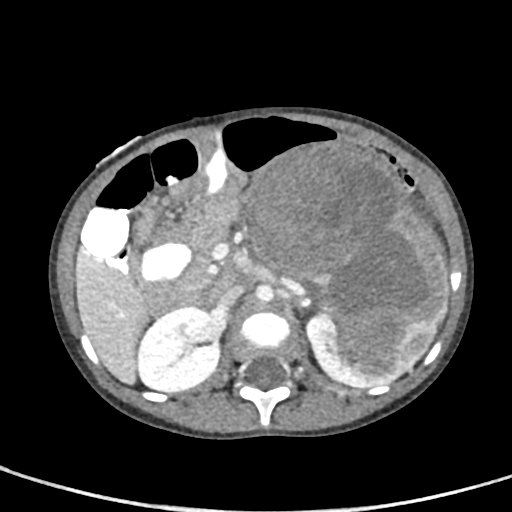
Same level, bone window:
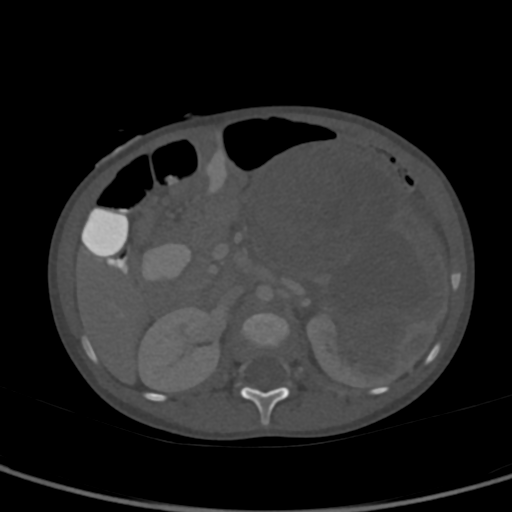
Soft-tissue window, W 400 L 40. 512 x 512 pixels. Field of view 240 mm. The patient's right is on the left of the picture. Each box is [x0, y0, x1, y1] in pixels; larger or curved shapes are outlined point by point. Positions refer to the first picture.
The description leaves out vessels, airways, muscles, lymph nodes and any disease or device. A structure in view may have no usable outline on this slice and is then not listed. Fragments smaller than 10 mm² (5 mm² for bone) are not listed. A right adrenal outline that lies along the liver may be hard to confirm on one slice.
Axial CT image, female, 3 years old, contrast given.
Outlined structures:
| Label | Position |
|---|---|
| Spinal canal | outline 261,357 273,358 281,365 284,371 282,381 277,386 268,390 261,389 255,386 246,377 246,369 248,366 |
| Liver | outline 78,251 129,278 148,308 149,320 135,349 136,378 133,384 119,380 107,369 84,327 76,293 |
| Pancreas | [193, 252, 211, 267] |
| Duodenum | outline 228,239 231,239 239,248 231,257 236,278 223,293 215,306 208,310 201,306 189,305 177,301 173,295 174,286 190,263 194,268 203,269 211,276 217,276 222,271 225,259 230,252 |
| Small intestine | [79, 245, 104, 263]; outline 217,127 220,129 221,150 227,161 237,171 251,176 244,199 244,223 231,237 214,244 210,251 200,250 191,256 171,287 171,297 181,306 169,309 153,320 146,298 130,276 130,219 151,195 152,204 160,204 164,208 158,217 161,221 180,221 187,207 202,198 202,193 198,192 185,200 174,201 169,196 169,189 194,177 202,169 202,149 197,134 |
| Large intestine | outline 190,137 199,145 199,170 187,179 154,189 129,216 129,272 127,274 107,264 103,257 91,253 80,239 81,230 96,198 116,171 156,146; outline 264,115 285,115 333,126 337,129 338,136 332,140 318,140 297,146 253,172 241,171 224,153 222,129 230,121; outline 358,141 376,144 394,154 416,175 418,183 415,189 410,193 403,188 392,177 377,157 356,145 355,143 |
| Right kidney | outline 185,307 203,309 214,320 220,346 217,366 209,377 190,389 180,392 152,389 141,380 137,369 141,340 162,316 |
| Left kidney | outline 316,142 346,144 375,158 408,195 414,210 435,230 445,247 450,280 450,302 445,321 419,360 385,385 353,387 325,373 312,352 304,328 306,321 318,309 318,288 308,280 265,267 258,260 248,234 246,200 254,175 281,156 |
| Skeleton | [82, 336, 97, 362]; [143, 392, 166, 401]; outline 244,386 252,387 262,392 267,392 275,388 285,386 289,390 289,394 285,398 275,403 269,414 268,423 264,425 261,422 261,414 255,403 250,399 244,398 240,394 240,390; outline 259,313 271,313 276,315 284,319 288,325 288,333 278,342 277,345 258,345 243,334 242,327 244,322 254,314; [369, 386, 388, 394]; [425, 343, 440, 363]; [451, 272, 460, 289] |
| Outer skin contour | outline 267,108 333,110 365,118 412,144 441,171 457,197 473,250 473,295 465,328 451,358 424,391 396,411 356,429 319,437 202,439 153,427 123,413 99,395 84,378 64,345 54,319 48,287 48,260 56,226 66,204 88,175 106,157 116,154 129,142 198,116 |